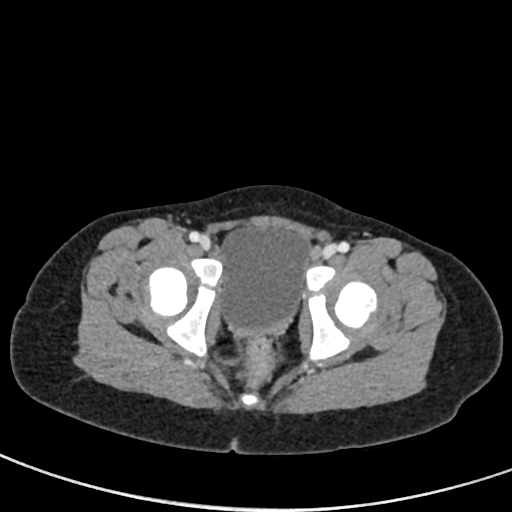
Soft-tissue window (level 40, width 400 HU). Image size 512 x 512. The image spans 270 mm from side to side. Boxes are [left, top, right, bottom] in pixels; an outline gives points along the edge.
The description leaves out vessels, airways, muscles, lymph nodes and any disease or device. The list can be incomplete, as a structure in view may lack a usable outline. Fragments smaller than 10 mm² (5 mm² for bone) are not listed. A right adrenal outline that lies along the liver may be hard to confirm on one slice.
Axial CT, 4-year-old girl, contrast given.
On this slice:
| Organ or tissue | Where |
|---|---|
| Bladder | outline 245,228 284,230 299,236 306,244 302,286 294,310 285,319 261,328 235,325 222,313 223,243 229,234 |
| Rectum | [244, 336, 275, 389] |
| Uterus with cervix | [265, 327, 276, 333] |
| Head of the right femur | [146, 267, 187, 316] |
| Head of the left femur | [335, 281, 377, 328] |
| Remaining bones | outline 200,286 214,292 213,300 209,307 204,327 205,352 202,355 198,355 186,349 173,339 167,332 169,326 180,320 194,305; [191, 259, 221, 286]; [243, 395, 256, 404]; [307, 266, 334, 290]; outline 321,294 325,297 325,309 327,314 335,327 347,338 349,342 346,348 331,356 312,359 310,356 310,351 313,343 314,332 308,301 311,297 |
| Body surface (skin) | outline 264,184 308,190 345,208 391,224 448,251 479,279 500,319 503,336 501,360 492,378 450,421 421,437 372,449 282,458 208,455 147,445 86,427 48,410 20,387 10,361 12,323 34,277 67,239 90,222 114,212 186,202 235,188 |